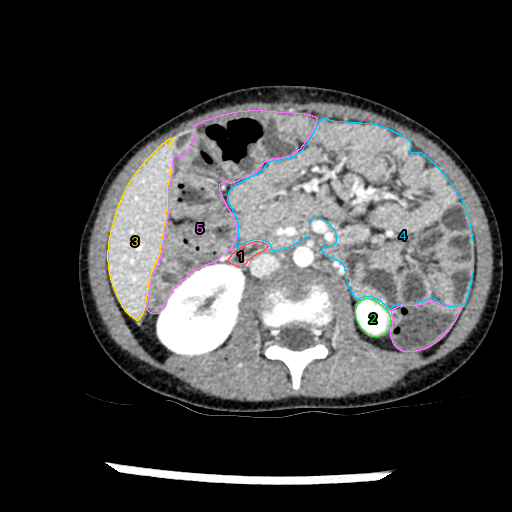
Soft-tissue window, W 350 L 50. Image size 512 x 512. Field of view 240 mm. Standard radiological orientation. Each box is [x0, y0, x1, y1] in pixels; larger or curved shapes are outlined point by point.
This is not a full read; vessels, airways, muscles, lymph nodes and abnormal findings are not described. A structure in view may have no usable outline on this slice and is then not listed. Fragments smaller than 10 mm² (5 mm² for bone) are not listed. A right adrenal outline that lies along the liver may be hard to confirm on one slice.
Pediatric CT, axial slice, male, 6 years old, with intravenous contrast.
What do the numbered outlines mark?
1: duodenum
2: left kidney
3: liver
4: small intestine
5: large intestine
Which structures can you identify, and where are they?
Liver at outline 169,138 172,138 171,168 160,252 149,278 143,313 136,320 124,310 112,285 107,261 108,241 118,204 128,183 144,161. The gallbladder is at [173, 129, 193, 155]. Duodenum at outline 254,241 263,242 268,246 263,251 257,253 250,258 242,267 238,267 227,261 231,254 237,249 245,244. Small intestine at outline 322,118 388,128 407,138 411,152 424,154 447,177 463,202 473,240 473,273 464,304 448,306 430,297 422,302 401,303 388,309 370,296 356,299 346,281 343,265 322,252 324,246 336,241 336,234 328,223 317,217 309,223 308,237 284,249 272,250 261,239 235,247 238,223 227,199 229,190 259,172 266,163 298,153. Large intestine: outline 248,110 304,113 315,116 317,121 304,144 292,155 269,159 256,172 219,185 236,223 233,246 215,262 198,268 183,279 171,291 163,308 158,313 151,313 146,305 151,277 162,251 173,157 181,156 190,147 196,124 223,114; outline 427,300 433,300 446,307 460,307 461,310 449,330 435,343 416,351 402,351 398,349 390,337 393,321 391,310 402,305 422,304. Right kidney at outline 214,264 233,266 244,276 233,328 226,339 210,351 198,355 176,353 158,338 158,318 182,282 198,270. The left kidney is at outline 364,298 375,300 381,304 389,313 391,320 390,326 384,334 379,336 371,336 363,331 359,326 355,316 355,308 357,303. The skeleton is at outline 315,287 325,293 327,296 328,304 324,310 328,316 327,321 319,324 312,321 294,319 277,326 272,326 266,323 264,317 274,307 275,296 292,303 297,303 308,298; outline 317,345 322,345 325,347 327,353 324,357 313,359 305,366 301,372 299,385 296,388 292,384 292,375 286,364 279,359 271,359 266,355 266,351 271,346 279,346 297,352. Outer skin contour at outline 271,85 339,90 400,112 442,139 467,165 482,187 493,210 501,242 499,300 491,324 476,350 459,368 432,387 398,401 367,407 227,413 179,403 146,388 111,360 94,335 80,291 79,252 88,216 112,168 134,144 178,114 222,94.